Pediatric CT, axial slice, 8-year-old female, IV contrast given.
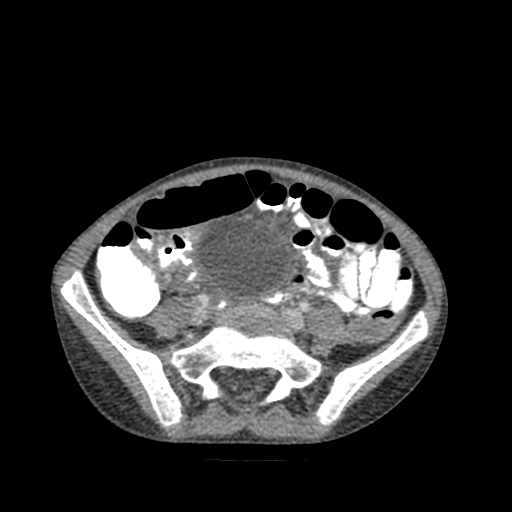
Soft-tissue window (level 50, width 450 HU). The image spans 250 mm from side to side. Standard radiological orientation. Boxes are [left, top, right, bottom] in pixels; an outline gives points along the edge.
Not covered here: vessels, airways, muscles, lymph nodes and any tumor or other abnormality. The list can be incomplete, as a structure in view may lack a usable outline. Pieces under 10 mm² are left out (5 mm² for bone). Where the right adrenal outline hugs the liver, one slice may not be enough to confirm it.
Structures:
Large intestine: outline 122,218 126,218 132,226 132,240 125,249 127,269 135,277 160,287 156,306 142,320 130,320 112,314 103,304 96,282 95,258 98,246 109,228; outline 249,168 267,169 273,178 260,196 244,209 192,227 171,231 145,229 134,217 135,209 141,201 169,186 194,184 208,176; [329, 197, 384, 242]; [349, 309, 404, 344]
Small intestine: outline 135,226 155,235 196,230 197,233 191,243 189,255 191,265 201,280 201,288 196,292 183,293 134,273 127,263 127,252 134,243; outline 297,180 332,192 333,200 326,220 329,227 347,242 376,245 391,229 399,236 413,274 412,291 404,309 380,306 365,312 345,313 320,297 294,299 280,305 261,303 262,298 287,288 296,267 297,253 292,239 292,219 282,213 260,212 256,205 276,181 290,184
Urinary bladder: outline 231,216 270,221 287,234 294,259 287,278 276,291 256,297 231,295 207,279 194,263 192,251 200,235 214,223
Bones: outline 76,271 80,273 94,305 109,323 108,325 134,348 148,351 159,359 169,386 180,404 181,416 177,422 165,425 160,421 146,389 128,361 62,295 63,284; outline 224,326 249,339 264,336 284,338 317,361 320,371 306,385 291,387 283,397 267,401 282,377 279,370 268,366 246,368 217,365 208,372 208,377 217,388 217,395 213,398 205,397 203,386 183,377 171,358 174,352 196,344 215,328; outline 421,311 424,313 426,320 427,334 368,378 346,402 337,417 331,422 323,424 317,415 317,411 329,395 336,376 345,369 366,362 384,351 402,334
Skin surface: outline 226,158 289,160 324,170 347,181 410,227 426,245 441,272 447,295 447,317 431,364 417,385 396,406 349,435 308,445 202,445 153,441 121,429 102,415 87,398 70,369 58,335 51,297 52,274 63,252 86,228 124,200 187,167